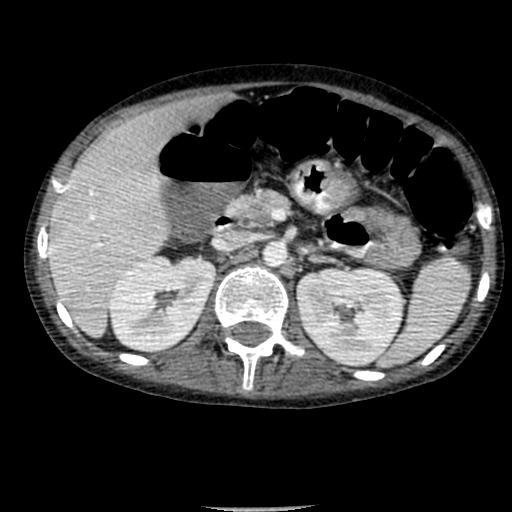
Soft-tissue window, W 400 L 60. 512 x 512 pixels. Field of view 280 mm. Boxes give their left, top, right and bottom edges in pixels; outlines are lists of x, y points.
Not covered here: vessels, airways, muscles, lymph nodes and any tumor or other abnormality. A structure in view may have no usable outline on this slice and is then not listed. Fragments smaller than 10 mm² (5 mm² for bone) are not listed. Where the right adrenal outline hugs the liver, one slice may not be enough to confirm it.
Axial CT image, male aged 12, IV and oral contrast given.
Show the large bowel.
Outline (288, 87) (318, 88) (373, 104) (419, 124) (443, 140) (463, 164) (474, 190) (475, 213) (469, 252) (453, 257) (444, 254) (431, 232) (415, 221) (406, 193) (393, 176) (384, 170) (362, 167) (357, 155) (347, 164) (332, 145) (325, 153) (312, 154) (298, 161) (280, 161) (256, 173) (220, 213) (211, 216) (210, 231) (206, 236) (175, 248) (170, 239) (169, 215) (161, 181) (162, 150) (175, 136) (211, 122) (229, 105) (256, 94).
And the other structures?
- Vertebral canal: left=233, top=321, right=267, bottom=345
- Liver: outline (226, 89) (235, 92) (229, 103) (207, 121) (174, 134) (160, 148) (157, 155) (158, 185) (165, 211) (166, 237) (155, 252) (131, 263) (117, 276) (107, 299) (105, 331) (100, 339) (93, 339) (72, 318) (55, 287) (50, 268) (50, 223) (66, 178) (89, 145) (116, 120) (161, 102)
- Spleen: outline (441, 258) (462, 261) (470, 270) (469, 286) (458, 314) (448, 328) (419, 355) (395, 367) (379, 368) (376, 365) (377, 360) (404, 329) (411, 288) (419, 270) (427, 262)
- Stomach: outline (313, 160) (326, 160) (344, 167) (357, 185) (358, 198) (349, 205) (320, 214) (313, 213) (299, 205) (288, 192) (285, 179) (294, 167)
- Pancreas: left=234, top=190, right=290, bottom=218
- Duodenum: left=213, top=214, right=236, bottom=233; left=322, top=212, right=370, bottom=250
- Small bowel: outline (362, 206) (388, 208) (402, 214) (412, 222) (421, 242) (421, 251) (410, 266) (400, 269) (385, 269) (367, 264) (364, 261) (373, 241) (372, 230) (366, 221) (349, 217) (347, 214) (349, 208)
- Right kidney: outline (153, 256) (161, 256) (172, 263) (184, 258) (205, 260) (215, 267) (215, 278) (190, 331) (166, 349) (147, 352) (125, 345) (114, 334) (110, 296) (116, 281) (130, 266)
- Left kidney: outline (329, 267) (342, 270) (370, 268) (383, 272) (395, 282) (403, 298) (403, 315) (395, 335) (366, 365) (344, 365) (329, 357) (308, 336) (300, 320) (297, 301) (299, 281) (306, 274)
- Bone: left=38, top=230, right=47, bottom=257; left=53, top=181, right=60, bottom=190; left=57, top=303, right=71, bottom=325; left=121, top=354, right=145, bottom=365; outline (247, 267) (262, 268) (281, 283) (287, 296) (287, 306) (279, 332) (286, 341) (302, 351) (297, 355) (279, 343) (274, 344) (268, 355) (262, 355) (256, 360) (251, 386) (248, 389) (244, 386) (244, 362) (237, 353) (229, 349) (227, 341) (231, 339) (252, 348) (267, 340) (273, 332) (269, 326) (254, 319) (244, 319) (225, 326) (215, 310) (216, 293) (222, 281) (232, 272); left=356, top=371, right=382, bottom=380; left=423, top=345, right=443, bottom=364; left=477, top=207, right=491, bottom=227; left=478, top=275, right=489, bottom=299
- Body surface (skin): outline (264, 63) (340, 68) (394, 86) (450, 122) (481, 160) (495, 192) (501, 218) (505, 251) (503, 284) (495, 312) (483, 335) (463, 361) (446, 375) (380, 397) (309, 409) (191, 403) (136, 391) (84, 371) (56, 347) (44, 329) (26, 284) (24, 237) (38, 189) (62, 146) (97, 114) (147, 86) (199, 70)